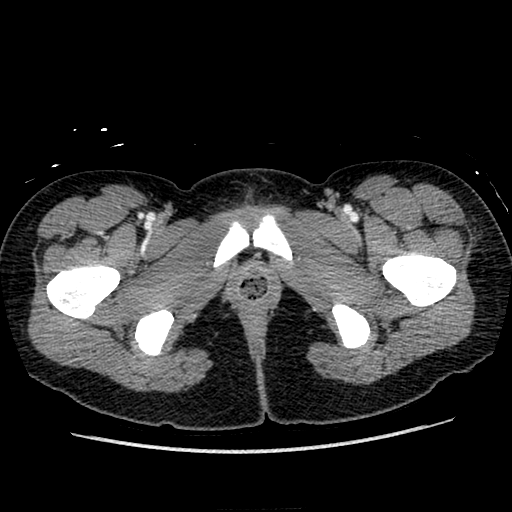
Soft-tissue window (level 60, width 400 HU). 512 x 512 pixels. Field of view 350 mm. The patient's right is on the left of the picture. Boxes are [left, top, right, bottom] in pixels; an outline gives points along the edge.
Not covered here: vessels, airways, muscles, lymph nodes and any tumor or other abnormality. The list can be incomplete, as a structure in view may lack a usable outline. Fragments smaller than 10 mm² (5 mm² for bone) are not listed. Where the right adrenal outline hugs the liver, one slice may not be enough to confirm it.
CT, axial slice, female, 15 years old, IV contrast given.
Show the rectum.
Outline 252,303 261,304 263,310 262,333 261,336 256,340 252,339 248,334 244,311 244,307.
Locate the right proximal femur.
Outline 92,267 110,268 118,273 118,281 113,289 93,306 93,311 87,317 76,317 56,307 48,295 48,284 61,272.
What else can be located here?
Uterus and cervix: outline 250,274 265,275 269,279 270,287 267,294 261,299 255,301 243,301 238,297 236,293 236,285 243,276
Left proximal femur: outline 406,256 438,258 450,265 455,271 455,279 448,292 428,305 412,304 407,295 392,284 383,273 383,267 388,260
Other bones: outline 161,309 167,310 172,315 173,321 162,344 160,352 156,355 149,355 142,351 138,346 138,343 135,339 136,326 143,317; outline 234,222 237,222 245,230 248,235 249,243 229,259 215,267 213,263 215,260 217,250; outline 267,215 273,217 276,225 283,234 291,250 292,258 290,260 287,260 281,255 274,253 268,249 254,245 253,233 259,227 262,218; outline 337,303 346,305 355,310 368,323 370,332 368,339 364,344 353,348 346,347 343,344 335,318 332,313 332,308
Outer skin contour: outline 383,160 415,160 452,172 483,199 510,244 510,295 493,348 474,368 448,378 419,401 379,417 330,425 287,425 268,421 246,429 194,432 171,427 147,427 102,415 46,387 28,371 1,296 0,244 1,237 19,210 51,182 77,172 129,170 159,176 185,187 213,174 240,168 281,170 319,181 347,166